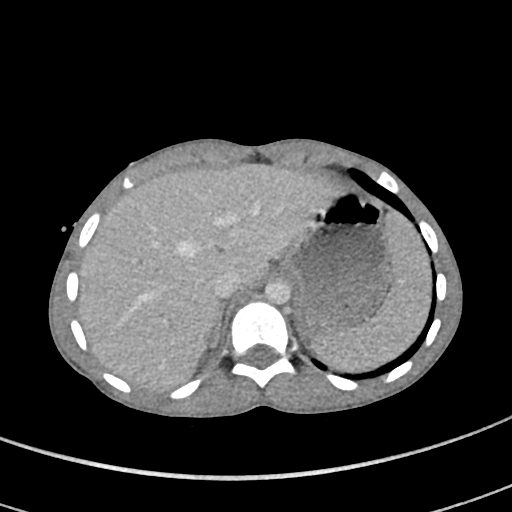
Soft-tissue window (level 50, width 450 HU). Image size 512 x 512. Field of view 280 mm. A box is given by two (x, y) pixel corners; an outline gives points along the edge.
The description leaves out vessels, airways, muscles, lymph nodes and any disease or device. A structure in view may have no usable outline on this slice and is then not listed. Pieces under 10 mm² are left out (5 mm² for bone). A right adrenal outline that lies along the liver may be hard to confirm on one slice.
CT, axial slice, 8 y, male, with contrast.
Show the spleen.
Outline (390, 210) (397, 211) (409, 222) (427, 255) (431, 272) (427, 316) (416, 338) (394, 358) (366, 371) (340, 371) (316, 355) (309, 340) (351, 328) (372, 317) (384, 303) (393, 281) (385, 228) (385, 215); about 24.3 cm² on this slice.
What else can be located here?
Spinal canal: (247, 343)-(274, 367)
Liver: outline (248, 162) (319, 174) (342, 187) (313, 209) (280, 252) (269, 260) (269, 269) (258, 283) (253, 286) (240, 283) (229, 297) (220, 301) (203, 355) (185, 383) (165, 392) (154, 392) (120, 377) (94, 355) (78, 309) (80, 269) (100, 221) (124, 194) (158, 176) (190, 169) (223, 169); about 104.4 cm² on this slice
Stomach: outline (350, 186) (376, 201) (383, 211) (389, 287) (381, 303) (366, 318) (336, 332) (309, 337) (302, 333) (298, 322) (298, 281) (277, 261) (314, 212) (326, 200); about 34.7 cm² on this slice
Right adrenal gland: (209, 300)-(227, 348)
Skeleton: (66, 273)-(77, 299); (72, 321)-(85, 347); outline (94, 215) (97, 215) (99, 218) (97, 225) (86, 244) (81, 245) (80, 233) (82, 228) (86, 222); (105, 374)-(129, 391); (124, 180)-(131, 187); (172, 380)-(198, 397); (232, 302)-(287, 353); outline (282, 358) (285, 358) (288, 361) (292, 367) (292, 371) (283, 371) (277, 373) (272, 376) (264, 385) (258, 384) (247, 375) (235, 373) (233, 370) (237, 364) (244, 364) (262, 370); (329, 375)-(355, 389); (378, 173)-(397, 191); (387, 362)-(411, 381); (420, 222)-(437, 250); (426, 320)-(439, 343); (436, 275)-(445, 298)
Outer skin contour: outline (202, 138) (244, 145) (261, 145) (290, 138) (333, 144) (390, 170) (429, 211) (445, 235) (457, 264) (461, 279) (461, 314) (445, 350) (416, 381) (369, 405) (334, 413) (301, 415) (263, 407) (228, 417) (182, 419) (127, 407) (105, 395) (66, 361) (52, 336) (48, 304) (56, 269) (76, 221) (100, 191) (129, 164) (168, 146)